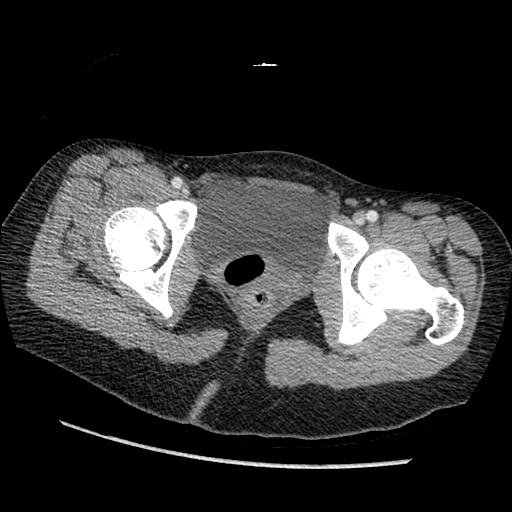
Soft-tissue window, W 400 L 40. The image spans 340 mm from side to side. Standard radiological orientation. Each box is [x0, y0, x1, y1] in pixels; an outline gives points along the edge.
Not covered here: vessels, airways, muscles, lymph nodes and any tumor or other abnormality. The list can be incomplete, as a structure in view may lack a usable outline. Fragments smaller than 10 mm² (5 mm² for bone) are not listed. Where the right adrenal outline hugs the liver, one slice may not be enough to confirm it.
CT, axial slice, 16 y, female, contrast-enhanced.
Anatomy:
| Organ or tissue | Where |
|---|---|
| Urinary bladder | outline 221,179 282,193 331,196 333,209 327,221 317,268 310,273 286,271 258,248 241,249 214,265 204,265 195,249 196,221 207,189 |
| Rectum | [236, 286, 274, 323] |
| Uterus and cervix | [216, 251, 295, 295] |
| Right femoral head | outline 127,207 142,207 153,213 159,220 164,233 163,250 159,259 138,270 117,268 110,259 105,241 105,228 108,219 117,211 |
| Left femoral head | outline 386,248 402,252 413,263 424,281 431,286 444,288 460,303 462,324 449,341 435,343 426,336 426,331 434,324 434,320 425,308 381,307 368,302 362,295 357,281 360,266 368,256 |
| Other bones | outline 175,200 193,204 196,207 196,216 193,227 184,237 170,272 167,293 172,312 170,316 166,317 119,277 122,271 138,271 148,267 155,273 167,260 172,248 171,230 156,211 156,208 160,204; outline 332,222 355,231 368,244 367,251 352,270 350,283 355,292 360,294 368,303 382,308 386,315 384,322 374,328 361,341 353,344 345,344 338,340 343,317 341,262 339,256 332,252 328,244 328,228 |
| Skin surface | outline 92,138 123,140 186,156 252,150 290,152 320,162 370,186 444,194 481,209 510,240 510,296 491,354 470,394 457,405 391,431 322,441 233,437 209,433 139,411 23,349 14,337 1,296 1,222 31,179 53,155 70,144 |